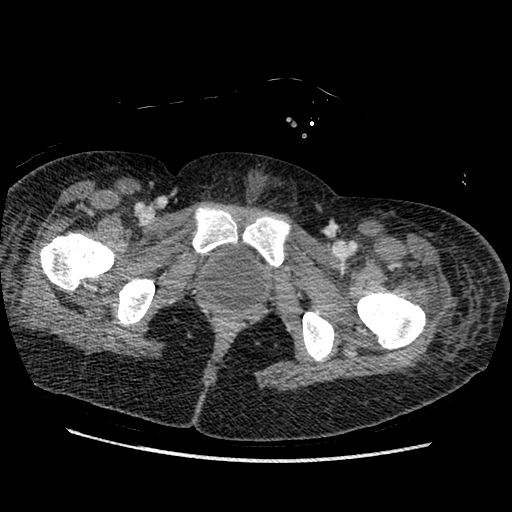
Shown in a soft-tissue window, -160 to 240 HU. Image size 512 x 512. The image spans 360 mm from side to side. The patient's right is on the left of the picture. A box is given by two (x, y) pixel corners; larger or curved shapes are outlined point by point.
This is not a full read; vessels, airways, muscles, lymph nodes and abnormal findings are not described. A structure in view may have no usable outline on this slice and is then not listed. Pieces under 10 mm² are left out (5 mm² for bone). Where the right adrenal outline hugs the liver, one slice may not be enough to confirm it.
Axial CT image, 12-year-old female, with intravenous and oral contrast.
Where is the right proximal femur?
Outline (67, 235) (79, 235) (102, 244) (113, 254) (113, 262) (108, 270) (81, 278) (78, 286) (73, 289) (53, 282) (47, 275) (42, 262) (44, 248) (55, 239); 13.6 cm².
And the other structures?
Urinary bladder: outline (225, 246) (248, 248) (261, 260) (267, 272) (267, 287) (262, 298) (245, 309) (233, 310) (219, 307) (210, 303) (202, 292) (201, 268) (212, 253); 17.4 cm²
Rectum: outline (216, 314) (228, 314) (239, 318) (241, 320) (241, 324) (238, 330) (230, 337) (222, 339) (219, 336) (213, 321) (213, 317); 2.7 cm²
Left proximal femur: outline (375, 294) (394, 296) (422, 309) (425, 316) (424, 323) (411, 342) (397, 349) (386, 349) (379, 343) (378, 336) (363, 322) (357, 310) (358, 302) (367, 296); 13.2 cm²
Other bones: outline (136, 279) (151, 280) (154, 285) (154, 294) (145, 313) (136, 322) (125, 324) (121, 322) (117, 315) (118, 305) (120, 302) (119, 293) (126, 284); outline (200, 208) (216, 211) (221, 210) (227, 213) (235, 224) (235, 234) (237, 237) (236, 240) (220, 243) (206, 252) (197, 251) (194, 248) (192, 242) (198, 231) (198, 220) (196, 216); outline (264, 217) (282, 221) (289, 227) (282, 243) (283, 260) (278, 266) (271, 264) (256, 247) (245, 241) (243, 237) (244, 232) (248, 226) (254, 224) (258, 219); outline (307, 312) (317, 312) (317, 314) (325, 320) (332, 327) (333, 330) (334, 335) (331, 349) (329, 353) (320, 360) (317, 360) (308, 352) (303, 340) (302, 319) (304, 314)
Skin surface: outline (95, 150) (144, 154) (172, 170) (209, 154) (259, 154) (299, 166) (344, 196) (417, 202) (457, 216) (490, 244) (510, 278) (510, 296) (486, 364) (458, 390) (412, 413) (346, 435) (281, 443) (221, 441) (193, 429) (157, 425) (42, 389) (33, 380) (20, 354) (1, 296) (1, 217) (11, 188) (29, 171) (56, 158)